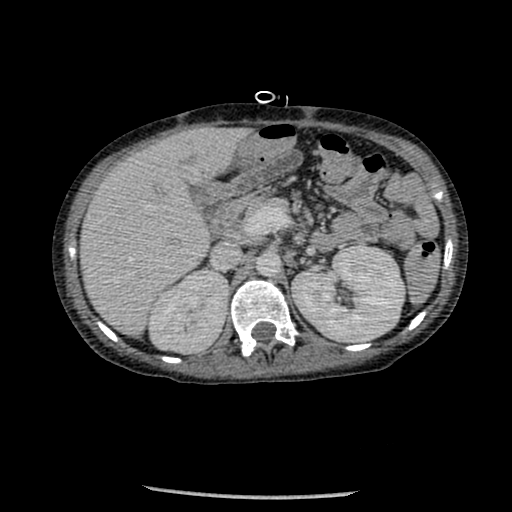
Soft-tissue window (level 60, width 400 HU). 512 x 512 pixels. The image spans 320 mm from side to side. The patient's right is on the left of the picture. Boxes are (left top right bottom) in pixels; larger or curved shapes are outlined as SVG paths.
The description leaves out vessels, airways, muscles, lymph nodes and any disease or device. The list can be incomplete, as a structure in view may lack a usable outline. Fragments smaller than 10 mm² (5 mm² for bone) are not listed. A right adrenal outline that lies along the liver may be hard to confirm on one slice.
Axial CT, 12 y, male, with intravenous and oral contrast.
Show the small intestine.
Outline M295 149H300L305 154V159L299 167L255 189L220 201L212 212L210 222H207L198 206L191 184L208 185L214 183L232 168L235 160L259 165Z; outline M370 151L384 155L402 176L413 172L418 174L437 215L438 234L435 238L419 234L415 224L416 211L409 205L386 199L382 195L386 181L382 179L374 200L387 211L385 218L377 225V241L347 242L323 254L308 241L309 236L315 231L321 234L329 232L333 228L335 216L349 208L328 194L323 186L340 184L353 178L361 168L360 156Z; 34.9 cm².
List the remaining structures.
Spinal canal: (252 321 276 340)
Liver: outline M203 127L250 130L236 143L225 171L205 183H184L207 227L209 247L194 268L171 281L156 295L142 333L126 335L99 315L84 288L80 265L84 217L98 186L117 165L156 142Z; 76.3 cm²
Pancreas: outline M273 197L287 199L289 202V211L286 212L278 206L268 205L258 208L249 216L246 217L247 212L254 205L262 200Z; 1.5 cm²
Duodenum: outline M265 187L268 188L267 194L252 204L245 211L230 235L224 237L214 231L212 223L214 214L219 206L224 202L233 200Z; 4.7 cm²
Large intestine: (235 123 296 160); (317 133 358 182); outline M392 211L404 214L411 220L415 235L419 240H434L441 248V264L436 285L428 298L419 305L415 306L410 301L408 294L404 270V260L408 252L384 243L379 236L381 224L388 219V213Z; 24.5 cm²
Right kidney: outline M195 270L216 272L227 281V309L221 331L211 345L197 353L179 354L160 349L152 343L148 334L151 307L163 291Z; 20.6 cm²
Left kidney: outline M353 245L374 246L389 254L398 265L406 293L394 327L368 340L341 342L323 334L308 320L295 303L290 284L301 272H323L333 284L339 303L353 308L356 303L354 289L333 269L334 254Z; 29.8 cm²
Bones: (70 248 74 256); (98 322 117 340); (162 357 180 363); outline M253 280L271 283L283 296L290 321L297 333L293 336L292 345L276 339L275 325L262 319L253 326L250 332L256 344L249 355L243 354L242 341L232 319L231 305L237 291L247 282Z; (347 344 369 350); (409 312 425 329); (436 192 441 198); (444 241 452 266)
Skin surface: outline M245 101L264 106L293 104L342 108L383 118L423 142L453 183L463 209L468 240L467 266L459 297L434 333L389 366L368 373L307 381L183 383L136 373L106 360L84 340L68 317L54 281L52 238L62 201L79 172L106 145L139 126L203 106Z